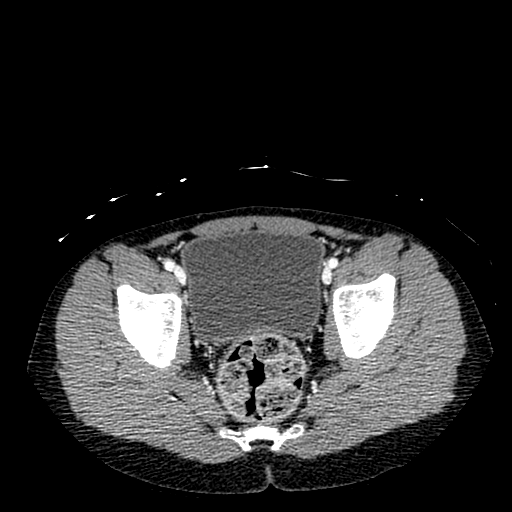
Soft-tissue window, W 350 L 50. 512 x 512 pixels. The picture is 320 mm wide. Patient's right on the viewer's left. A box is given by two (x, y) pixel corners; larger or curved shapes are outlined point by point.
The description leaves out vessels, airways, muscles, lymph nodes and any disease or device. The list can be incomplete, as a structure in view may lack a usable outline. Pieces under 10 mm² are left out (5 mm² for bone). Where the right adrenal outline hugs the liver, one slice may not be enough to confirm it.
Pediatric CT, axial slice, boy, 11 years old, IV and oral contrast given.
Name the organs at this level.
Urinary bladder and rectum.
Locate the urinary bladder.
Outline (258, 231) (310, 237) (320, 242) (322, 254) (317, 269) (319, 303) (314, 327) (302, 337) (256, 330) (227, 343) (206, 343) (193, 328) (184, 248) (207, 236).
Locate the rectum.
Outline (261, 333) (276, 334) (296, 343) (306, 367) (305, 382) (299, 402) (288, 418) (271, 424) (243, 423) (224, 406) (218, 393) (217, 375) (224, 354) (234, 342).
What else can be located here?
- Skeleton: outline (124, 284) (146, 294) (174, 293) (180, 299) (180, 330) (175, 356) (170, 360) (169, 365) (160, 368) (144, 360) (121, 330) (117, 289); outline (296, 424) (302, 427) (302, 432) (295, 437) (287, 438) (284, 440) (278, 449) (271, 448) (274, 444) (274, 441) (272, 439) (255, 438) (247, 443) (250, 448) (248, 450) (245, 450) (235, 440) (229, 437) (223, 437) (220, 434) (220, 431) (224, 428) (236, 434) (239, 434) (259, 425) (275, 428) (277, 432) (280, 435) (282, 435); outline (384, 273) (395, 279) (391, 322) (368, 354) (359, 358) (349, 357) (343, 350) (334, 318) (333, 294) (342, 286) (368, 283)
- Outer skin contour: outline (245, 206) (308, 208) (392, 224) (439, 253) (465, 283) (489, 337) (487, 363) (473, 389) (447, 424) (423, 448) (397, 467) (360, 483) (316, 491) (269, 489) (242, 495) (213, 495) (158, 487) (119, 471) (99, 457) (68, 429) (36, 386) (28, 362) (42, 312) (56, 284) (79, 260) (111, 238) (138, 228) (191, 214)